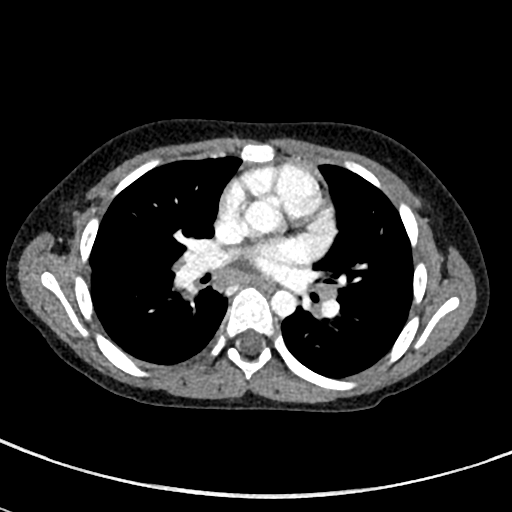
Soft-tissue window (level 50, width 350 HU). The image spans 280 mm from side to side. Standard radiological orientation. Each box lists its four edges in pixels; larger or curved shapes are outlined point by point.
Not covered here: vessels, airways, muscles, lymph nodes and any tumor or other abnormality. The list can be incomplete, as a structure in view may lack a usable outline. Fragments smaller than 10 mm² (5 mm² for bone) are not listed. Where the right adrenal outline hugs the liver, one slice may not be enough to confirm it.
Pediatric CT, axial slice, boy, 6 years old, with contrast.
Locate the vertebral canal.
At left=240, top=329, right=261, bottom=355.
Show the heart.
Outline (279, 162) (308, 169) (323, 187) (333, 208) (336, 226) (333, 238) (316, 259) (302, 265) (275, 266) (253, 261) (235, 252) (222, 235) (221, 210) (228, 188) (242, 174).
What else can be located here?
Right lung: outline (220, 158) (236, 158) (239, 164) (219, 194) (211, 224) (213, 233) (209, 237) (196, 237) (185, 235) (178, 227) (170, 235) (183, 250) (168, 269) (173, 274) (169, 290) (188, 304) (193, 318) (197, 313) (196, 302) (207, 288) (225, 301) (225, 312) (208, 341) (192, 355) (173, 363) (143, 359) (112, 338) (96, 311) (92, 297) (94, 270) (90, 258) (100, 225) (116, 197) (145, 174) (175, 162)
Left lung: outline (323, 164) (346, 168) (380, 189) (396, 207) (413, 254) (413, 299) (407, 321) (390, 350) (377, 363) (345, 378) (327, 377) (302, 364) (287, 348) (280, 329) (282, 320) (299, 306) (318, 318) (332, 318) (339, 311) (335, 286) (325, 282) (314, 268) (336, 233) (334, 209) (319, 170)
Esophagus: left=251, top=278, right=275, bottom=293
Bone: outline (45, 272) (50, 273) (54, 277) (78, 322) (86, 331) (87, 333) (85, 335) (83, 335) (73, 324) (66, 309) (57, 295) (42, 283) (41, 276); left=75, top=277, right=91, bottom=318; outline (92, 220) (97, 221) (97, 229) (89, 253) (87, 257) (83, 260) (80, 251) (80, 242) (86, 226); outline (99, 335) (115, 346) (144, 374) (134, 375) (124, 371) (113, 364) (104, 355) (98, 345) (97, 337); outline (153, 161) (156, 161) (157, 163) (115, 193) (116, 188) (124, 178) (143, 165); left=212, top=337, right=223, bottom=354; left=227, top=288, right=271, bottom=335; outline (230, 348) (235, 349) (239, 355) (239, 358) (243, 362) (247, 363) (258, 362) (261, 353) (266, 348) (269, 349) (270, 357) (247, 378) (244, 370) (229, 357) (228, 350); left=242, top=145, right=272, bottom=161; outline (279, 336) (281, 337) (283, 345) (288, 352) (303, 366) (320, 376) (331, 380) (347, 382) (352, 384) (352, 386) (347, 389) (325, 388) (308, 381) (295, 373) (286, 363) (281, 353) (276, 347) (276, 340); outline (346, 163) (356, 164) (364, 168) (376, 178) (379, 185) (374, 184) (352, 170) (347, 166); outline (414, 318) (417, 318) (418, 324) (413, 338) (405, 351) (397, 359) (392, 361) (391, 354) (394, 344) (406, 325); outline (402, 205) (406, 206) (409, 209) (416, 222) (417, 239) (414, 244) (412, 244) (400, 214) (400, 207); left=414, top=264, right=426, bottom=301; outline (452, 297) (456, 297) (458, 299) (457, 306) (441, 316) (431, 329) (424, 342) (418, 347) (416, 347) (417, 342) (430, 320) (436, 312)
Body surface (skin): outline (174, 118) (339, 122) (376, 130) (405, 146) (451, 193) (477, 238) (489, 284) (487, 311) (477, 332) (451, 362) (433, 375) (371, 407) (345, 412) (151, 405) (108, 391) (71, 367) (53, 351) (10, 298) (4, 269) (12, 242) (32, 209) (96, 148) (136, 126)